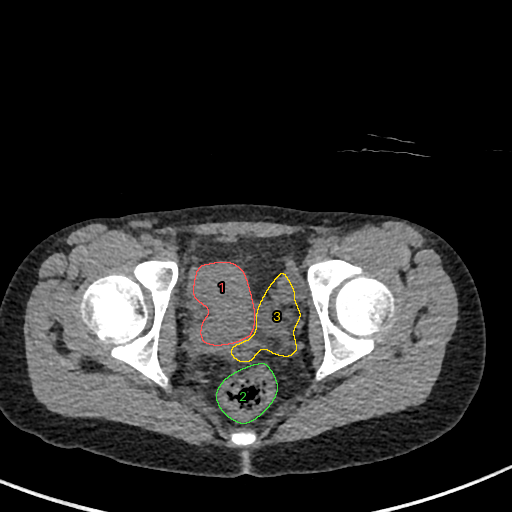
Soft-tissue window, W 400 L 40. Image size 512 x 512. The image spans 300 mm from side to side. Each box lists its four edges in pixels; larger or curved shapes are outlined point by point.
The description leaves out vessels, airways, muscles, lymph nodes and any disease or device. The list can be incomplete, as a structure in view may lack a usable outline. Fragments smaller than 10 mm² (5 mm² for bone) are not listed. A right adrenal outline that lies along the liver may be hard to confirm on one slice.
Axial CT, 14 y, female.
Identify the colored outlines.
1: uterus with cervix
2: rectum
3: large bowel
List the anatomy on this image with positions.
Head of the right femur: outline (116, 275) (129, 278) (139, 286) (148, 316) (143, 329) (136, 337) (122, 344) (109, 344) (85, 322) (80, 314) (80, 303) (86, 289) (93, 282)
Uterus with cervix: outline (214, 262) (230, 262) (243, 271) (254, 308) (254, 325) (250, 335) (239, 341) (221, 345) (209, 344) (202, 340) (200, 330) (208, 310) (193, 294) (196, 271) (201, 265)
Rectum: outline (258, 363) (266, 364) (272, 371) (277, 383) (277, 391) (272, 402) (259, 416) (249, 422) (240, 423) (228, 417) (221, 410) (216, 400) (216, 392) (223, 380) (229, 375)
Large bowel: outline (280, 273) (285, 274) (289, 280) (300, 313) (293, 331) (296, 350) (291, 355) (283, 356) (261, 349) (251, 360) (239, 361) (233, 357) (231, 349) (236, 344) (247, 340) (254, 333) (256, 313) (260, 301) (270, 284)
Head of the left femur: outline (364, 277) (375, 279) (386, 287) (393, 298) (393, 311) (389, 321) (380, 330) (369, 335) (357, 335) (348, 331) (338, 320) (336, 299) (339, 291) (346, 283)
Remaining bones: outline (149, 261) (170, 261) (177, 266) (177, 279) (169, 294) (157, 339) (157, 361) (166, 378) (163, 385) (112, 355) (114, 348) (124, 346) (145, 336) (152, 328) (155, 315) (152, 293) (134, 273) (139, 264); left=232, top=433, right=255, bottom=444; outline (329, 260) (342, 260) (358, 267) (361, 271) (346, 277) (331, 290) (327, 304) (328, 319) (339, 330) (352, 338) (372, 340) (373, 348) (354, 361) (318, 378) (317, 373) (324, 360) (325, 343) (322, 324) (308, 282) (308, 270) (314, 264)
Body surface (skin): outline (216, 204) (261, 204) (312, 212) (394, 216) (419, 224) (443, 239) (461, 258) (473, 279) (485, 325) (485, 361) (481, 381) (460, 419) (430, 443) (376, 463) (278, 477) (214, 478) (153, 471) (85, 451) (56, 447) (23, 431) (1, 415) (1, 294) (21, 262) (39, 243) (58, 230) (84, 220)